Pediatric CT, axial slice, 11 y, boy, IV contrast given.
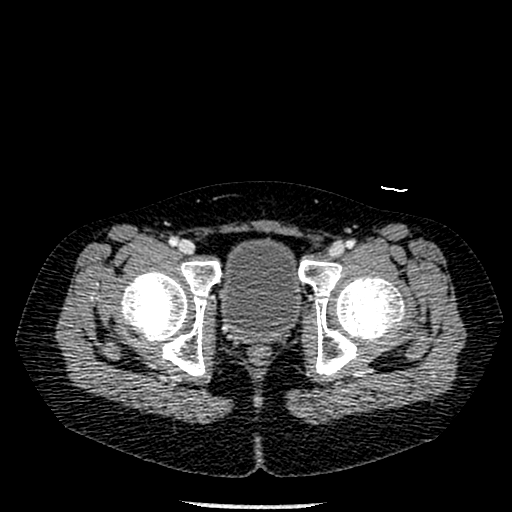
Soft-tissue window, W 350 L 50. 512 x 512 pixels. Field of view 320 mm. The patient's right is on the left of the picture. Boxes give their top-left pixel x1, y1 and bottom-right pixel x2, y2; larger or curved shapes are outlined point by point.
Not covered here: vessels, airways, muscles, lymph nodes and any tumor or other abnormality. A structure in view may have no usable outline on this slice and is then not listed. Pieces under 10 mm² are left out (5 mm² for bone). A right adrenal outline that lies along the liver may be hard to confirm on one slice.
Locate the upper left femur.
Outline [365, 278, 378, 278, 390, 282, 401, 295, 403, 306, 401, 316, 396, 324, 373, 338, 360, 338, 351, 335, 343, 328, 337, 315, 337, 301, 343, 289, 352, 282].
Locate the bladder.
Outline [260, 239, 281, 244, 293, 256, 299, 310, 292, 327, 282, 335, 268, 340, 250, 340, 233, 335, 226, 329, 221, 296, 224, 271, 231, 251, 243, 242].
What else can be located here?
- Upper right femur: outline [152, 273, 163, 274, 172, 279, 182, 290, 186, 304, 185, 314, 179, 327, 169, 336, 159, 340, 144, 337, 128, 322, 122, 309, 122, 296, 128, 285, 139, 276]
- Rectum: x1=247 y1=345 x2=270 y2=370
- Remaining bones: outline [188, 262, 216, 262, 220, 269, 218, 281, 208, 289, 202, 298, 205, 302, 201, 326, 201, 354, 204, 370, 200, 375, 190, 374, 164, 358, 162, 354, 165, 344, 189, 333, 194, 327, 196, 319, 195, 294, 182, 272, 182, 266]; outline [304, 260, 329, 262, 337, 264, 341, 268, 341, 274, 327, 296, 325, 323, 329, 330, 337, 331, 349, 340, 354, 345, 356, 354, 331, 374, 320, 373, 316, 369, 318, 358, 316, 302, 319, 297, 313, 287, 301, 280, 299, 276, 300, 264]; x1=397 y1=318 x2=403 y2=325
- Body surface (skin): outline [248, 180, 312, 186, 376, 208, 429, 218, 457, 233, 475, 253, 495, 292, 501, 324, 477, 383, 451, 420, 432, 439, 373, 463, 323, 475, 279, 477, 254, 473, 243, 477, 211, 477, 162, 467, 88, 439, 67, 427, 47, 403, 22, 359, 16, 337, 34, 280, 56, 245, 69, 233, 90, 222, 195, 188]